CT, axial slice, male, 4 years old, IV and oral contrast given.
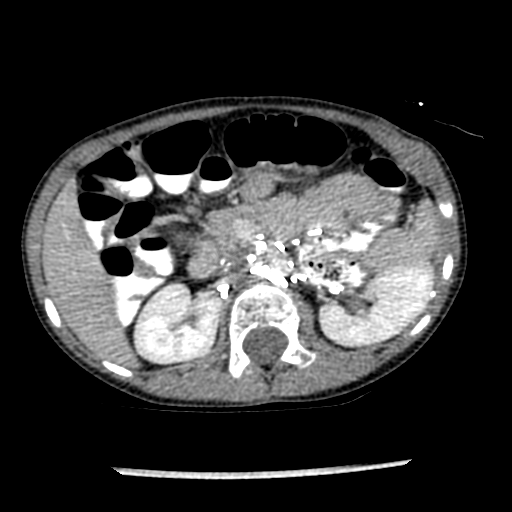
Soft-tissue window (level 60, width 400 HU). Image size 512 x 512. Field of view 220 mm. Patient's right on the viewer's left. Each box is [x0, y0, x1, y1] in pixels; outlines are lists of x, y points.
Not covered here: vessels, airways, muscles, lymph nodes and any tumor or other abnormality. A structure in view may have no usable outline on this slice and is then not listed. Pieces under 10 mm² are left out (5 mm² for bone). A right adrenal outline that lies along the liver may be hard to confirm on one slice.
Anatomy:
The liver is at outline 71,177 74,179 79,214 109,279 117,319 139,361 138,367 114,361 85,343 69,324 46,278 43,262 45,224 54,202. The large intestine is at outline 245,106 306,111 345,120 363,128 402,164 407,174 405,188 401,193 388,191 363,174 337,168 260,163 241,169 230,187 221,193 178,195 156,191 151,201 158,227 171,245 172,271 143,298 135,315 124,327 112,277 103,266 82,217 76,173 108,148 143,132; outline 395,217 398,219 390,226 378,231 357,256 356,260 366,275 365,281 360,286 349,283 331,286 316,283 305,275 298,264 300,246 308,238 326,234 339,238 368,221. Right kidney at outline 173,284 184,286 192,297 205,292 214,292 219,296 214,340 211,348 203,355 173,362 153,362 146,359 136,347 136,324 146,304 161,290. The duodenum is at [189, 239, 220, 277]. Pancreas: outline 340,174 358,176 395,195 398,198 396,211 391,215 370,217 340,234 328,227 316,226 279,241 263,229 225,256 216,241 204,233 208,217 215,210 279,194 303,196 318,183. Small intestine: [240, 170, 276, 201]. The spinal canal is at [243, 329, 288, 361]. Left kidney: outline 413,264 427,264 432,268 431,291 422,309 397,333 369,344 345,345 322,330 319,317 321,306 337,303 355,316 367,316 375,306 374,300 365,291 372,278. Skeleton at [45, 299, 60, 326]; [103, 361, 131, 376]; outline 261,283 289,294 299,318 297,339 300,345 308,352 315,354 315,357 309,364 302,367 283,361 281,357 288,346 288,337 278,327 268,324 256,326 247,332 242,341 242,350 248,357 249,363 238,377 234,377 229,370 232,308 236,299 244,291; [411, 315, 429, 334]; [439, 203, 452, 217]; [442, 255, 452, 279]. Outer skin contour: outline 213,97 299,98 358,108 416,134 430,143 444,159 457,185 465,217 467,255 463,279 449,310 432,335 389,374 353,392 319,401 235,408 164,406 137,399 104,383 72,360 42,325 26,285 21,235 28,204 43,174 65,150 94,132 141,114.